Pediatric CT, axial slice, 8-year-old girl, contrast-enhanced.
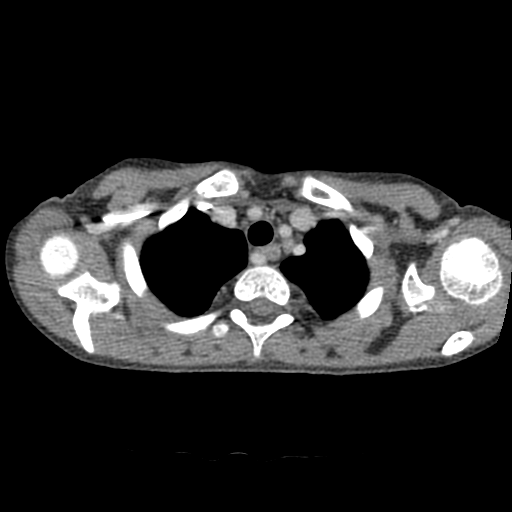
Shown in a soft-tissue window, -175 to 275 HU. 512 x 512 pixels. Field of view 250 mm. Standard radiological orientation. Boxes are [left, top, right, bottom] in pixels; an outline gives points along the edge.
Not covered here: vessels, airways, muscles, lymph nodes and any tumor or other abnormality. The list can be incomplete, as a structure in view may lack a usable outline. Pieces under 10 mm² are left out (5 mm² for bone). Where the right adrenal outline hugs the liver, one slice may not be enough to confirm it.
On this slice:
Right lung: outline 190,209 204,214 213,224 241,232 247,245 247,260 241,269 219,286 206,309 196,315 181,315 152,290 141,261 146,243 183,218
Spinal canal: [246, 298, 275, 319]
Esophagus: [259, 243, 281, 259]
Left lung: outline 326,220 340,222 361,253 367,271 367,281 361,296 334,317 321,315 304,290 289,279 280,267 288,258 302,256 306,252 304,239 307,234
Bones: [41, 236, 77, 275]; outline 86,272 99,282 116,284 119,288 119,299 114,305 106,311 91,312 88,315 90,337 93,345 91,352 84,348 73,325 73,316 77,303 73,299 58,293 59,287; outline 126,247 130,247 135,252 145,284 139,295 131,288 126,277 124,269 124,251; [158, 200, 187, 227]; outline 210,314 214,316 213,319 204,329 200,329 196,332 180,333 170,328 172,324 195,319; [196, 170, 238, 197]; [213, 324, 227, 335]; outline 234,309 239,310 245,316 247,323 254,327 268,326 273,323 278,316 282,314 288,314 293,319 286,326 281,327 271,333 262,342 259,353 255,355 254,345 251,337 241,326 232,319 230,315 230,313; [234, 266, 289, 304]; outline 307,177 320,181 339,192 347,200 349,204 349,209 342,207 336,209 308,199 303,194 304,180; [350, 226, 373, 257]; [359, 288, 382, 317]; outline 411,265 413,265 415,268 420,281 426,285 432,286 434,289 434,294 430,299 421,301 413,306 415,308 418,308 424,304 427,306 425,309 412,311 405,300 402,291 402,283 404,277 408,268; outline 469,238 481,240 494,254 498,261 497,268 502,277 498,291 479,304 473,304 448,293 440,278 444,252 452,244 458,244; [442, 331, 472, 355]
Skin surface: outline 139,157 182,162 227,161 268,172 396,172 419,178 460,202 491,212 510,222 511,235 510,303 499,331 486,348 455,363 373,374 169,373 111,368 78,359 42,334 21,310 4,271 4,245 15,225 42,202 69,192 118,162